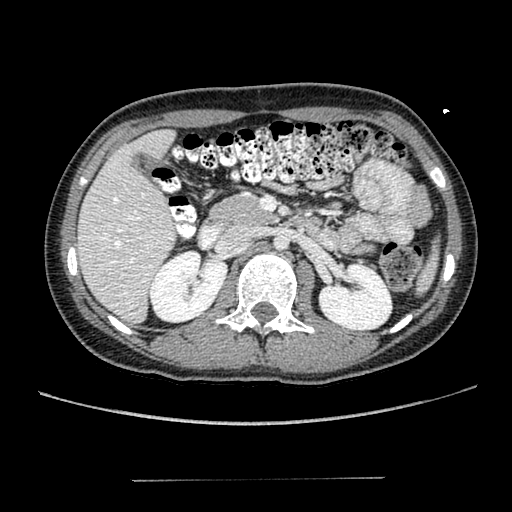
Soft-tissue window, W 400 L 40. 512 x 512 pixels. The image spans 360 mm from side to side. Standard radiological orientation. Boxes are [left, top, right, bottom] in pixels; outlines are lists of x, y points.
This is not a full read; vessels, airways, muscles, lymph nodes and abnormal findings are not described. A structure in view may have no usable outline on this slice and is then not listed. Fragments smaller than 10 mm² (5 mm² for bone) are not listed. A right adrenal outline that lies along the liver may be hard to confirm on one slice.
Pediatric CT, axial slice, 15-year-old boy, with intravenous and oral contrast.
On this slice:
The spinal canal is at outline 258,303 268,303 274,306 277,309 276,316 267,322 257,320 251,314 250,309. The liver is at outline 164,129 173,129 175,133 161,157 140,150 129,159 131,166 159,190 176,233 172,248 149,282 145,318 134,324 103,306 90,291 78,257 79,214 82,200 106,160 132,140; 61.4 cm². Spleen: outline 434,244 437,246 435,277 433,282 427,289 424,290 422,293 417,294 416,293 418,289 418,280 428,262; 2.7 cm². Pancreas: outline 248,195 256,196 259,199 259,208 272,214 275,219 266,225 246,226 235,225 209,218 209,211 216,203 227,198; 7.4 cm². Duodenum: outline 206,222 220,223 224,226 224,229 211,248 202,249 198,245 197,236 200,227; 2.8 cm². Small intestine: outline 264,184 280,184 285,186 293,185 299,191 294,194 278,193 264,187; outline 370,157 397,166 408,161 412,163 411,176 426,187 430,219 423,228 413,232 411,240 386,239 370,255 351,256 339,250 328,250 306,231 300,221 315,218 322,228 335,229 356,210 362,209 353,194 352,177 360,164; outline 340,176 344,176 345,180 341,184 330,189 315,190 305,187 305,185 308,183 328,182; 37.5 cm². Large intestine at outline 159,166 165,166 177,173 182,183 183,191 195,205 197,213 197,227 193,235 188,239 182,238 179,235 169,203 163,191 150,176 150,171; outline 346,119 389,133 407,148 404,161 396,163 371,154 359,160 353,171 331,179 293,183 276,179 252,184 234,180 232,170 225,166 206,169 170,154 187,132 215,136 223,130 263,126 274,120 329,123; outline 388,242 414,244 419,246 422,251 423,262 421,268 409,289 404,293 396,292 389,286 380,266 380,252 384,245; 68.0 cm². The right kidney is at outline 188,250 194,250 200,255 200,268 209,255 222,259 227,265 225,277 217,295 204,312 186,321 164,321 155,314 151,304 152,280 164,264; 20.1 cm². The left kidney is at outline 351,264 365,266 373,270 389,290 391,312 388,318 377,327 349,329 329,319 320,307 318,297 322,288 330,285 338,285 351,290 356,288 356,284 346,269; 16.5 cm². The bones are at outline 70,248 74,249 77,262 76,272 74,274 70,272 67,264 67,257; [108, 316, 131, 333]; outline 264,254 282,257 290,266 296,281 296,293 290,308 291,314 298,321 310,326 313,332 301,330 280,332 267,326 266,324 279,313 268,298 255,303 250,309 250,313 257,320 252,327 246,326 239,331 227,323 216,322 237,309 240,274 255,256; [390, 315, 411, 331]; [430, 168, 445, 187]; outline 449,254 453,257 454,270 450,277 446,280 444,279 443,274 446,266 446,259. The skin surface is at outline 291,82 344,84 392,96 426,124 450,157 469,194 477,229 473,281 453,323 431,346 399,365 319,387 295,387 271,381 269,384 256,381 178,381 123,369 94,356 60,315 48,286 44,264 44,236 52,198 78,148 106,117 142,98 192,88.